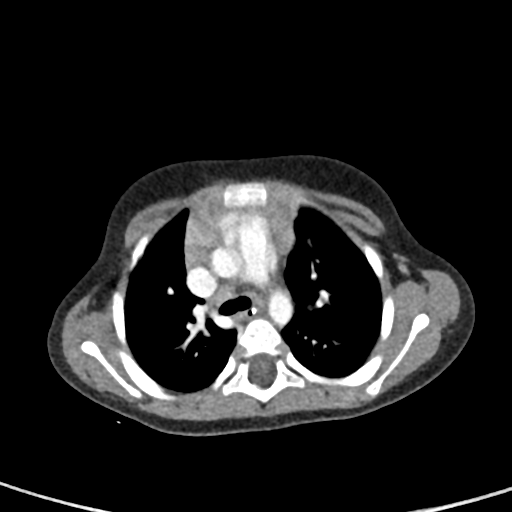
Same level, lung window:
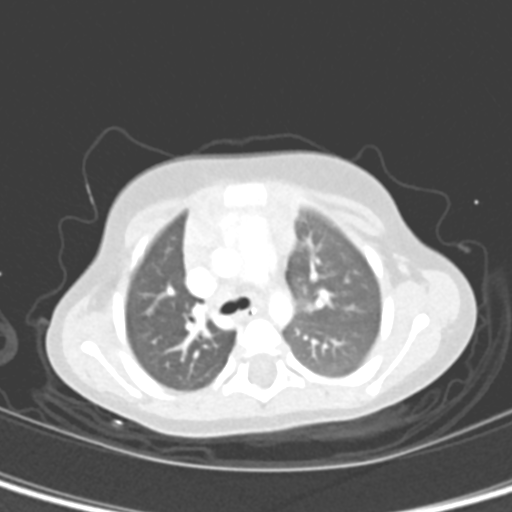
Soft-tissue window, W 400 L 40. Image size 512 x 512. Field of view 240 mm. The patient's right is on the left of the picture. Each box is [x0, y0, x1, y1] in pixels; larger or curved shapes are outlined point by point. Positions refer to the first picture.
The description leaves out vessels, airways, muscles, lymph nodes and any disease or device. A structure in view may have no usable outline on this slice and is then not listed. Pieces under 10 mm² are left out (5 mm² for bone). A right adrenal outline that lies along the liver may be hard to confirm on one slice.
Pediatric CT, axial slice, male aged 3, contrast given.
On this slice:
| Organ or tissue | Where |
|---|---|
| Spinal canal | [249, 354, 275, 386] |
| Right lung | outline 184,211 187,215 183,232 185,286 199,302 191,308 193,320 185,324 188,334 179,347 185,350 199,333 209,337 208,320 223,330 235,332 235,343 223,368 208,385 192,391 167,387 147,373 128,342 125,314 132,273 159,232 |
| Left lung | outline 303,205 322,211 351,238 364,254 382,290 377,342 367,360 343,377 324,377 307,369 294,357 281,335 292,315 294,303 284,283 282,270 294,240 294,219 |
| Thymus | [186, 208, 221, 265]; [266, 204, 291, 253] |
| Esophagus | [240, 303, 263, 321] |
| Skeleton | outline 86,341 90,341 96,345 104,359 115,372 127,384 139,392 140,395 138,397 132,395 96,357 82,350 81,346; [113, 294, 124, 341]; outline 120,352 126,354 156,384 161,392 168,396 168,398 156,397 141,389 126,371 122,358 120,356; [133, 238, 147, 262]; outline 230,357 232,357 235,362 234,368 221,383 217,387 215,387 214,386 216,381 226,367; outline 280,360 290,372 303,381 303,386 286,386 265,401 242,391 232,391 224,394 223,387 237,373 238,368 241,364 247,365 247,380 257,388 261,390 266,390 273,384 277,377 277,362; [224, 185, 265, 205]; [239, 319, 280, 355]; outline 288,353 290,353 304,368 314,375 328,382 309,380 287,362; outline 377,356 381,359 379,366 372,376 363,383 358,385 345,385 334,382 343,380 350,376; [365, 247, 381, 276]; outline 420,314 425,314 428,317 428,324 415,335 400,360 382,380 378,391 374,394 369,393 366,390 367,388 388,370 403,349 409,337 413,321; [382, 298, 393, 338] |
| Outer skin contour | outline 281,154 326,156 361,170 385,191 408,229 459,272 471,293 474,315 467,341 454,360 416,391 363,415 276,430 212,436 159,431 106,408 72,387 50,358 50,325 61,301 95,259 110,214 123,192 148,172 174,162 |